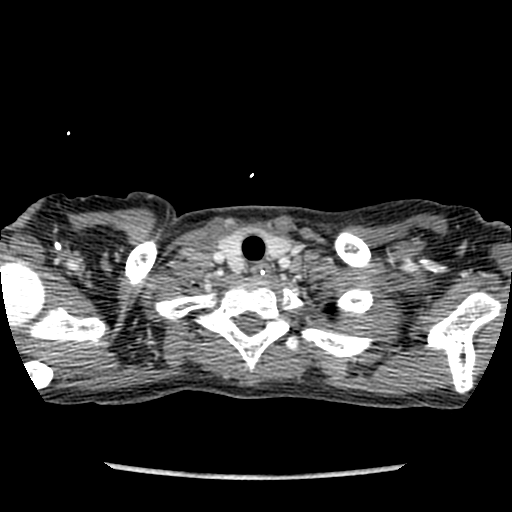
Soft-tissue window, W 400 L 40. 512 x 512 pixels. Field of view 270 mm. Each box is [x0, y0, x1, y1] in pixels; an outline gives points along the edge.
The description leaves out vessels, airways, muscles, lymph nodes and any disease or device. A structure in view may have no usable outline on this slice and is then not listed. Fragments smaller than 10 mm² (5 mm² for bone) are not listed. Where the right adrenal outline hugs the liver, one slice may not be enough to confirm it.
Axial CT image, 12 y, boy, contrast-enhanced.
Anatomy:
Spinal canal: outline 245,313 254,313 262,319 262,325 257,331 243,331 238,326 239,317
Esophagus: [251, 262, 270, 277]
Bones: outline 19,262 23,263 24,266 37,275 43,287 44,300 40,309 32,317 27,318 26,321 22,321 19,324 13,325 9,321 9,315 7,313 1,267 7,263 16,264; outline 30,361 38,361 52,370 53,375 45,386 37,386 35,381 31,377 32,374 29,372 25,365 27,362; outline 58,308 62,308 70,316 78,319 97,318 104,325 105,329 96,342 90,339 82,341 71,339 47,339 32,335 30,331 32,329 31,326 40,322 49,314 50,311; outline 150,241 155,245 156,250 154,262 145,276 136,284 132,284 130,282 130,279 126,275 125,267 127,259 131,252 138,245; outline 209,294 213,295 211,299 214,303 211,306 203,306 191,309 180,317 176,317 173,319 160,314 156,309 156,304 159,302 169,301 178,297 191,297; outline 239,287 248,292 259,288 265,288 272,292 276,300 277,318 289,326 286,332 263,350 251,369 233,344 216,331 197,321 201,316 207,316 218,309 226,293 with a hole 246,309 256,311 263,317 274,317 277,320 269,322 264,330 248,337 229,319; [281, 288, 302, 309]; [286, 338, 296, 348]; outline 310,328 330,332 333,334 357,338 368,338 370,341 368,345 359,353 356,353 351,356 340,357 327,352 325,349 316,345 312,340 308,340 303,337 302,332; outline 343,233 349,233 356,236 367,246 370,252 370,257 366,265 361,267 352,266 339,256 335,248 335,243 338,237; outline 354,289 367,290 371,294 372,304 368,309 362,313 357,313 348,310 347,311 338,304 338,300 347,291; outline 480,292 496,300 500,308 496,316 480,325 472,334 475,354 471,374 472,384 461,392 456,389 453,383 446,351 443,348 429,346 427,339 430,330 436,324 453,312 467,297
Skin surface: outline 136,192 154,194 185,211 244,205 343,210 393,200 421,199 464,206 510,226 510,301 481,376 466,400 450,411 382,409 289,397 247,399 198,391 179,392 118,406 62,405 48,400 26,369 1,303 1,228 46,196 119,196